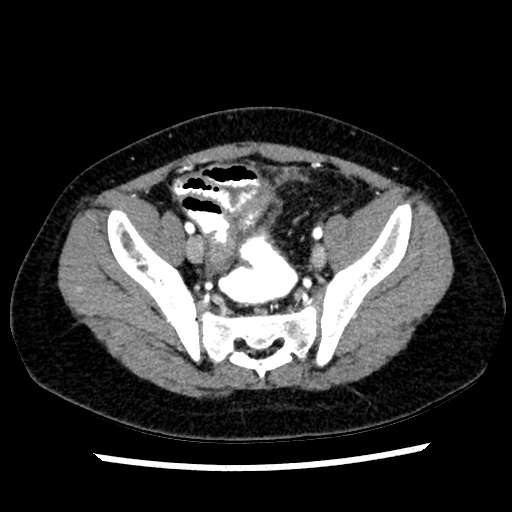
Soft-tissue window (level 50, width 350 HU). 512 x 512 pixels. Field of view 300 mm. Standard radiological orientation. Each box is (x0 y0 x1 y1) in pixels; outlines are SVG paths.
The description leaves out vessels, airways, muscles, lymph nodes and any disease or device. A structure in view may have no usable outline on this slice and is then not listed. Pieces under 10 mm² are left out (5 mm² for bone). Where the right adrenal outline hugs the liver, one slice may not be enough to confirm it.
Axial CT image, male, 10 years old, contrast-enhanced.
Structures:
| Organ or tissue | Where |
|---|---|
| Small bowel | outline M219 162H241L258 169L273 193V200L236 245L235 258L229 269L207 277L203 267V236L177 208L169 187L177 176Z |
| Rectum | outline M258 231L267 234L297 274L298 281L294 288L279 300L254 306L241 305L227 297L219 288L217 281L219 277L237 265L239 261L237 249L240 243Z |
| Bone | outline M114 210L125 214L151 250L177 271L189 292L195 307L194 319L198 328L197 360L190 355L150 293L127 273L115 258L108 237V218Z; outline M308 306L316 311V327L315 336L304 355L299 356L292 351L288 362L267 369L262 376L253 368L235 364L230 357L234 352H242L251 359L263 360L284 345L285 339L282 336L264 347H253L242 337H236L232 341V351L217 361L210 356L204 345L202 317L207 312L231 319L262 318L297 313Z; outline M405 204L409 206L411 220L402 258L365 294L344 326L331 357L325 363L319 364L317 354L322 337L321 317L328 285L338 272L369 251L394 211Z |
| Body surface (skin) | outline M248 106L300 108L342 120L406 150L431 167L449 185L497 274L504 297L503 317L495 343L485 367L471 385L407 419L360 433L271 443H204L151 435L101 419L62 400L32 377L12 332L10 300L24 257L61 193L85 169L145 136L202 114Z |